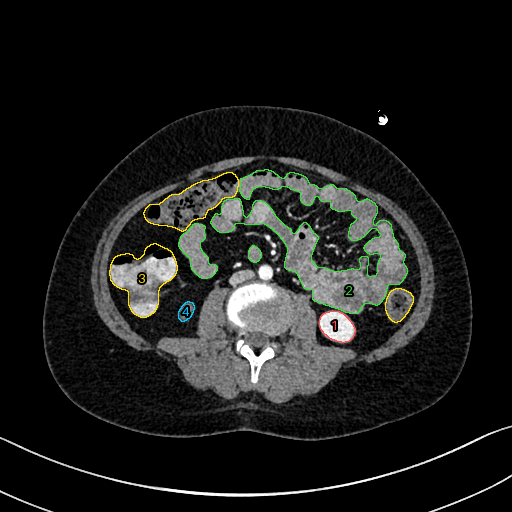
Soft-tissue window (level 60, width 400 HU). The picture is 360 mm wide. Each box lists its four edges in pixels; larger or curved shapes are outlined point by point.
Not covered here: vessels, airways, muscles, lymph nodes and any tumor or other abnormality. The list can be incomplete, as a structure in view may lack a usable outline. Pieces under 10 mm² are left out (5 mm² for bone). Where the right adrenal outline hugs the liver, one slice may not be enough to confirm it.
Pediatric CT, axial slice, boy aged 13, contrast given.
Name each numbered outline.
1: left kidney
2: small intestine
3: large intestine
4: right kidney
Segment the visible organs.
| Structure | Location |
|---|---|
| Large intestine | outline (153, 243) (172, 252) (177, 270) (175, 275) (159, 288) (158, 304) (155, 311) (146, 317) (140, 317) (134, 314) (128, 305) (128, 292) (117, 287) (110, 280) (110, 264) (115, 256) (125, 253) (132, 254) (137, 259) (144, 253) (145, 248); outline (226, 172) (232, 172) (238, 179) (235, 195) (223, 198) (215, 207) (207, 211) (205, 217) (193, 220) (185, 230) (181, 231) (171, 226) (153, 224) (145, 219) (143, 212) (149, 204) (158, 204) (171, 194) (178, 194) (197, 182) (214, 178); left=385, top=288, right=413, bottom=322 |
| Small intestine | outline (194, 223) (202, 224) (205, 226) (205, 238) (200, 242) (200, 247) (208, 257) (208, 262) (217, 266) (217, 270) (215, 273) (207, 278) (199, 277) (191, 269) (189, 258) (178, 246) (180, 236) (186, 232); outline (264, 169) (282, 178) (289, 172) (298, 173) (319, 188) (333, 184) (352, 192) (358, 201) (367, 198) (374, 202) (377, 213) (373, 223) (388, 221) (399, 249) (405, 254) (403, 262) (407, 273) (403, 280) (399, 284) (389, 284) (379, 304) (365, 303) (357, 313) (345, 312) (312, 299) (312, 290) (304, 288) (297, 274) (284, 267) (287, 247) (267, 225) (236, 223) (231, 231) (217, 231) (210, 221) (215, 213) (221, 212) (224, 200) (239, 198) (246, 217) (253, 202) (261, 200) (293, 233) (303, 222) (310, 226) (318, 236) (311, 255) (318, 267) (333, 271) (358, 269) (359, 258) (367, 256) (367, 274) (376, 274) (380, 255) (369, 254) (363, 247) (380, 234) (372, 228) (360, 239) (351, 240) (348, 231) (356, 218) (350, 210) (332, 209) (329, 201) (321, 201) (317, 196) (310, 205) (306, 205) (300, 200) (298, 191) (286, 186) (278, 189) (258, 186) (252, 190) (249, 199) (244, 198) (239, 191) (240, 178); left=248, top=245, right=261, bottom=262 |
| Right kidney | left=178, top=301, right=194, bottom=321 |
| Left kidney | left=319, top=311, right=355, bottom=342 |
| Bones | outline (250, 284) (265, 284) (270, 287) (275, 294) (267, 299) (260, 299) (254, 303) (249, 303) (242, 308) (237, 313) (239, 319) (244, 324) (243, 326) (240, 326) (234, 323) (229, 318) (228, 303) (231, 296) (237, 289); outline (240, 340) (242, 340) (243, 343) (248, 346) (256, 356) (258, 356) (268, 347) (270, 347) (274, 352) (273, 356) (267, 359) (261, 365) (257, 375) (257, 380) (255, 382) (252, 381) (252, 368) (250, 362) (246, 357) (240, 353) (237, 348) (237, 343) |
| Skin surface | outline (228, 106) (305, 110) (360, 130) (389, 149) (416, 176) (444, 213) (455, 233) (467, 269) (471, 292) (471, 335) (467, 356) (456, 380) (439, 400) (421, 413) (365, 433) (315, 441) (287, 439) (255, 431) (167, 437) (133, 431) (95, 417) (71, 401) (54, 379) (44, 349) (44, 305) (54, 261) (72, 219) (103, 178) (155, 132) (185, 116) |